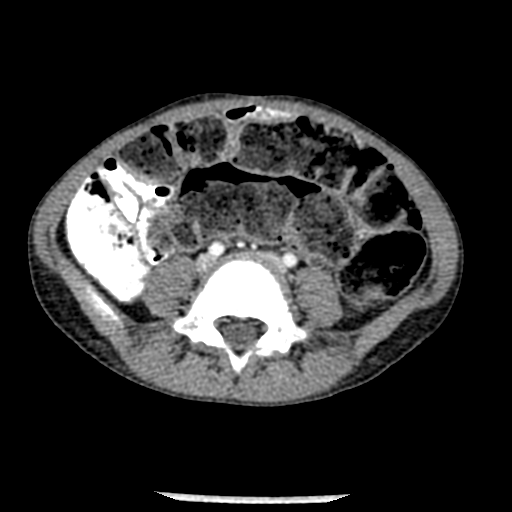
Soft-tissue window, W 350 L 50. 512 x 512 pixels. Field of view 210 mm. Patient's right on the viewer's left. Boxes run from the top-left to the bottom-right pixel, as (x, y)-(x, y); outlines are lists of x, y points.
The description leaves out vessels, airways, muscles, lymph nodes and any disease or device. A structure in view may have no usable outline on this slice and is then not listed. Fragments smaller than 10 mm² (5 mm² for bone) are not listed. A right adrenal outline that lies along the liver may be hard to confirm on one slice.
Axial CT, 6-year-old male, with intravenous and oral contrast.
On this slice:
The large intestine is at outline (95, 169) (102, 175) (115, 203) (131, 225) (141, 255) (148, 265) (145, 285) (133, 300) (126, 303) (109, 293) (85, 271) (66, 238) (64, 222) (68, 204); outline (203, 112) (216, 112) (229, 122) (242, 118) (278, 120) (302, 115) (345, 130) (379, 149) (411, 189) (430, 245) (425, 262) (409, 288) (383, 309) (359, 311) (341, 297) (332, 272) (311, 267) (283, 244) (268, 245) (232, 235) (208, 242) (196, 251) (177, 252) (153, 242) (148, 231) (149, 221) (171, 198) (175, 187) (138, 178) (120, 162) (116, 150) (144, 128); 75.2 cm². Small intestine at outline (110, 154) (113, 154) (117, 162) (140, 182) (148, 186) (168, 185) (173, 188) (172, 195) (152, 212) (146, 221) (146, 232) (150, 241) (161, 250) (170, 253) (166, 259) (155, 265) (150, 265) (135, 227) (119, 206) (104, 174) (98, 167) (98, 164); (222, 104)-(289, 120); 6.2 cm². Bones: outline (93, 293) (111, 310) (117, 318) (116, 319) (114, 319) (109, 313) (104, 314) (102, 309) (96, 307) (96, 302) (92, 297); outline (237, 260) (259, 264) (273, 275) (294, 325) (305, 333) (304, 337) (292, 341) (286, 351) (276, 349) (262, 355) (256, 352) (260, 349) (256, 344) (268, 329) (264, 321) (257, 317) (231, 314) (217, 317) (212, 323) (227, 348) (238, 358) (251, 352) (239, 370) (233, 367) (224, 347) (195, 342) (174, 328) (176, 321) (189, 313) (213, 274) (223, 265). The skin surface is at outline (201, 93) (238, 96) (283, 94) (321, 102) (368, 127) (424, 171) (451, 209) (463, 247) (462, 275) (454, 302) (442, 323) (425, 341) (373, 379) (341, 393) (294, 405) (244, 407) (181, 399) (139, 385) (88, 355) (53, 323) (36, 296) (28, 265) (28, 230) (38, 203) (72, 164) (110, 135) (176, 100).